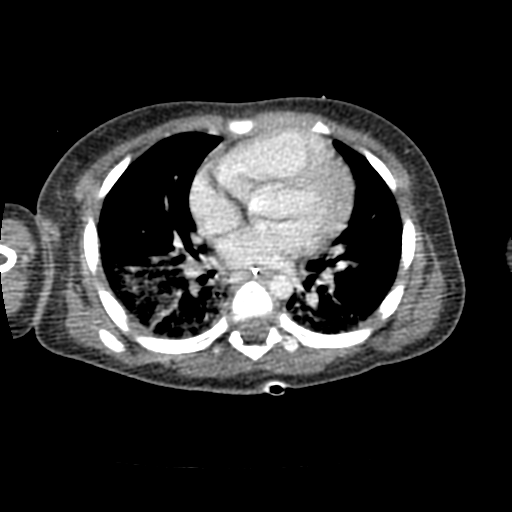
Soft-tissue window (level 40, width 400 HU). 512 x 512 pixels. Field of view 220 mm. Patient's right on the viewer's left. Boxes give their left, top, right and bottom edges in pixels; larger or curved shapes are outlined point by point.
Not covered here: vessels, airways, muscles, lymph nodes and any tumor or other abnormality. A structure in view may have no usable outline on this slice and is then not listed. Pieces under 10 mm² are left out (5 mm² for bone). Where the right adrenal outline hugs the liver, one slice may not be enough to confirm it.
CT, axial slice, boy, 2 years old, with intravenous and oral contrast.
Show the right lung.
Outline (185, 132) (216, 136) (219, 141) (203, 158) (189, 186) (187, 206) (194, 225) (188, 233) (190, 246) (185, 245) (173, 228) (171, 248) (164, 254) (147, 257) (148, 261) (158, 259) (173, 268) (190, 265) (194, 270) (191, 280) (180, 279) (161, 287) (161, 292) (173, 292) (178, 297) (178, 310) (149, 330) (143, 325) (148, 322) (153, 306) (139, 296) (129, 301) (127, 292) (120, 290) (114, 275) (114, 270) (120, 265) (106, 263) (98, 225) (107, 195) (128, 167) (158, 142); left=181, top=296, right=194, bottom=308; left=193, top=287, right=203, bottom=297; outline (216, 282) (230, 284) (233, 290) (233, 295) (227, 310) (211, 326) (202, 330) (199, 327) (196, 327) (194, 324) (200, 324) (202, 322) (206, 311) (206, 301) (211, 295) (212, 286).
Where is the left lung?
Outline (337, 142) (362, 156) (391, 193) (401, 224) (401, 245) (395, 276) (378, 304) (364, 316) (350, 313) (345, 318) (341, 315) (341, 320) (335, 322) (332, 329) (322, 332) (294, 319) (286, 305) (295, 296) (318, 311) (322, 293) (340, 307) (342, 303) (334, 295) (336, 277) (358, 265) (344, 257) (348, 245) (338, 240) (349, 226) (358, 184) (350, 165) (336, 148).
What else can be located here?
- Heart: outline (284, 127) (303, 127) (318, 133) (345, 164) (353, 183) (349, 217) (329, 244) (302, 260) (264, 263) (228, 256) (213, 247) (196, 225) (189, 201) (192, 184) (205, 160) (219, 147) (257, 131)
- Spinal canal: left=242, top=320, right=266, bottom=342
- Esophagus: left=244, top=264, right=267, bottom=279
- Bones: left=0, top=245, right=16, bottom=272; outline (89, 219) (91, 219) (93, 222) (97, 237) (98, 256) (94, 271) (92, 271) (87, 264) (83, 246) (84, 231) (89, 222); outline (126, 158) (129, 158) (129, 161) (124, 170) (107, 192) (104, 195) (99, 196) (99, 191) (108, 174); outline (101, 289) (108, 292) (123, 310) (126, 317) (125, 322) (128, 328) (126, 330) (118, 326) (106, 311) (99, 294) (99, 291); left=99, top=329, right=123, bottom=351; outline (223, 317) (225, 318) (227, 324) (224, 331) (204, 348) (192, 352) (185, 352) (179, 354) (157, 352) (148, 349) (137, 339) (139, 337) (151, 337) (159, 339) (180, 340) (195, 337) (211, 329); outline (271, 328) (275, 328) (279, 335) (281, 336) (281, 339) (274, 343) (256, 359) (253, 359) (237, 349) (229, 340) (232, 332) (237, 331) (239, 332) (239, 336) (244, 346) (265, 346) (267, 344) (266, 339); left=230, top=121, right=252, bottom=133; outline (248, 283) (259, 285) (264, 288) (272, 303) (271, 310) (261, 315) (252, 315) (245, 317) (243, 319) (236, 320) (234, 319) (235, 314) (232, 309) (232, 303) (237, 291) (244, 284); outline (282, 314) (285, 314) (291, 321) (311, 332) (326, 335) (335, 335) (368, 329) (369, 334) (362, 341) (350, 346) (336, 348) (311, 347) (302, 343) (291, 332) (280, 325) (279, 317); left=284, top=337, right=297, bottom=350; left=313, top=122, right=328, bottom=133; outline (365, 151) (377, 158) (387, 168) (395, 180) (395, 187) (393, 189) (371, 164) (366, 156); left=380, top=285, right=403, bottom=318; left=402, top=220, right=416, bottom=268
- Skin surface: outline (294, 96) (332, 98) (374, 112) (401, 130) (430, 165) (445, 202) (464, 281) (459, 318) (438, 345) (415, 357) (344, 379) (240, 395) (175, 389) (140, 381) (55, 353) (12, 325) (1, 305) (1, 213) (32, 201) (58, 161) (79, 139) (116, 116) (153, 104) (244, 102)